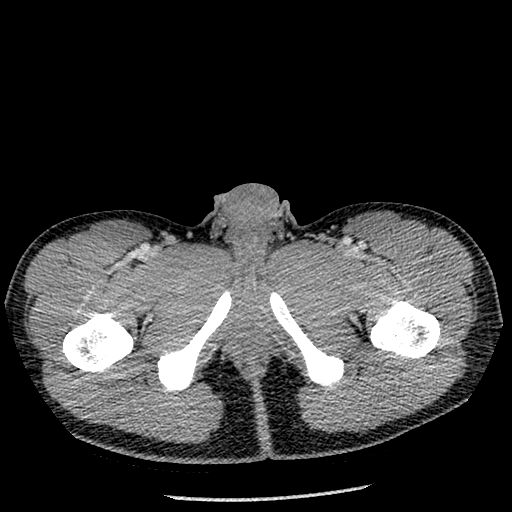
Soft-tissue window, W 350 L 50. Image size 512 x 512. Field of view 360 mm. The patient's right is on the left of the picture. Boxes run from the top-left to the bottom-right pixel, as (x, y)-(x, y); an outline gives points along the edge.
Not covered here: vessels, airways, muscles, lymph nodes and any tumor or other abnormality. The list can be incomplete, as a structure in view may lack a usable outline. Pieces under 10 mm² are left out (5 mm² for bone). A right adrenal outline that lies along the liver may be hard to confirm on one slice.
CT, axial slice, male, 15 years old.
Structures:
Right proximal femur: outline (100, 314) (119, 324) (129, 334) (132, 342) (131, 348) (121, 358) (105, 367) (95, 370) (83, 370) (75, 366) (66, 356) (63, 347) (64, 339) (71, 331)
Rectum: (241, 327)-(262, 351)
Left proximal femur: outline (401, 301) (432, 315) (437, 320) (439, 326) (437, 339) (431, 349) (423, 355) (414, 356) (382, 349) (371, 340) (371, 332) (374, 325) (393, 306)
Other bones: outline (225, 292) (229, 294) (231, 304) (225, 317) (208, 336) (199, 350) (189, 384) (182, 389) (169, 390) (158, 376) (158, 362) (160, 358) (166, 354) (183, 349) (190, 342) (202, 328) (217, 301); outline (273, 293) (279, 295) (289, 314) (313, 345) (321, 352) (337, 358) (343, 363) (343, 372) (339, 379) (325, 385) (310, 378) (300, 348) (278, 321) (272, 310) (270, 297)
Skin surface: outline (249, 183) (271, 188) (302, 222) (311, 222) (351, 204) (397, 202) (427, 208) (458, 224) (485, 256) (493, 274) (501, 310) (501, 325) (495, 344) (472, 391) (450, 412) (390, 441) (361, 451) (318, 459) (175, 465) (117, 455) (81, 440) (66, 427) (40, 393) (12, 333) (6, 310) (6, 293) (21, 256) (51, 226) (92, 212) (136, 210) (179, 224) (194, 224) (208, 213) (219, 195)